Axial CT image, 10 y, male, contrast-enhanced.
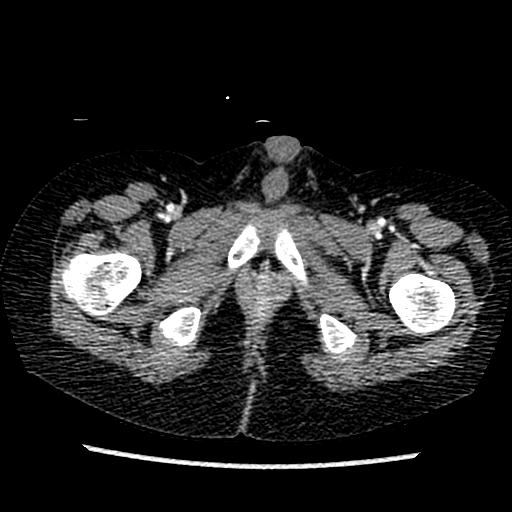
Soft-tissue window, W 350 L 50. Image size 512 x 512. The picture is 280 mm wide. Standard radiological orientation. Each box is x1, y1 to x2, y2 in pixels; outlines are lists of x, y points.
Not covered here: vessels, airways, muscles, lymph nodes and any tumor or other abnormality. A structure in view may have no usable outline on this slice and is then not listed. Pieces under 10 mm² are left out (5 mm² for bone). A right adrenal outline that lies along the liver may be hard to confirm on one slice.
Outlined structures:
| Label | Position |
|---|---|
| Prostate gland | x1=254 y1=271 x2=272 y2=290 |
| Upper right femur | outline [81, 253, 125, 254, 134, 258, 139, 265, 140, 278, 137, 285, 104, 315, 98, 316, 86, 312, 69, 296, 65, 288, 64, 269, 74, 256] |
| Upper left femur | outline [412, 274, 442, 282, 450, 288, 453, 294, 453, 313, 449, 321, 437, 330, 427, 333, 413, 331, 398, 315, 390, 300, 389, 293, 392, 288, 403, 277] |
| Remaining bones | x1=159 y1=307 x2=200 y2=345; outline [248, 226, 253, 227, 255, 234, 259, 240, 256, 246, 256, 250, 242, 264, 231, 267, 228, 261, 228, 253, 235, 241]; outline [284, 230, 290, 235, 295, 248, 302, 259, 304, 272, 304, 277, 302, 279, 292, 272, 278, 258, 276, 253, 275, 243, 279, 237, 279, 234]; x1=320 y1=314 x2=355 y2=353 |
| Body surface (skin) | outline [271, 136, 294, 138, 354, 170, 407, 167, 455, 176, 491, 194, 508, 212, 510, 298, 489, 359, 465, 398, 420, 419, 343, 441, 313, 445, 273, 445, 246, 438, 193, 441, 158, 435, 101, 415, 61, 395, 28, 369, 1, 299, 0, 257, 1, 248, 21, 213, 49, 180, 81, 160, 107, 152, 154, 149, 204, 158] |